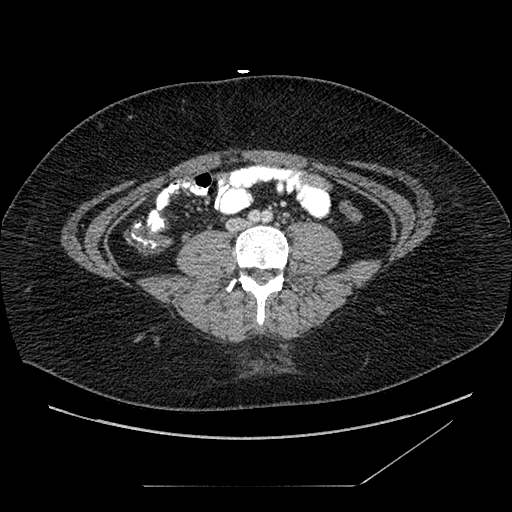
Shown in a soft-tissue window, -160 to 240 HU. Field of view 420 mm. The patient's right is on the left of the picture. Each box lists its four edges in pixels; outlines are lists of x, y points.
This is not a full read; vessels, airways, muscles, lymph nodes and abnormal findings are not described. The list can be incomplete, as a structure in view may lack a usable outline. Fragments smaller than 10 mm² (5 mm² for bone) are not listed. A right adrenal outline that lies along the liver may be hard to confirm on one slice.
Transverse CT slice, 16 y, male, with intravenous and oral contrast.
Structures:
[{"structure": "small intestine", "location": ["outline (236, 166) (288, 168) (318, 174) (330, 186) (329, 215) (324, 220) (317, 219) (275, 181) (266, 180) (251, 187) (253, 201) (236, 214) (224, 215) (218, 212) (209, 195) (184, 194) (172, 203) (172, 221) (167, 229) (156, 232) (149, 227) (148, 218) (159, 192) (174, 178) (197, 170)"]},
{"structure": "large intestine", "location": ["outline (136, 223) (141, 223) (154, 232) (167, 236) (172, 240) (171, 244) (159, 254) (152, 257) (146, 257) (133, 246) (123, 235) (125, 230)", "left=338, top=199, right=361, bottom=222"]},
{"structure": "skeleton", "location": ["left=228, top=282, right=234, bottom=289", "left=235, top=226, right=287, bottom=267", "outline (242, 276) (250, 278) (261, 286) (277, 276) (281, 276) (283, 279) (280, 289) (272, 292) (266, 298) (263, 307) (264, 318) (260, 323) (257, 320) (258, 305) (256, 298) (250, 291) (242, 286) (240, 281) (240, 278)"]},
{"structure": "outer skin contour", "location": ["outline (255, 74) (305, 76) (360, 90) (426, 126) (473, 166) (491, 188) (510, 221) (510, 290) (497, 330) (470, 353) (404, 385) (359, 399) (305, 407) (224, 413) (156, 411) (99, 397) (30, 366) (23, 359) (14, 338) (2, 295) (0, 239) (1, 221) (38, 163) (71, 129) (114, 102) (171, 84)"]}]